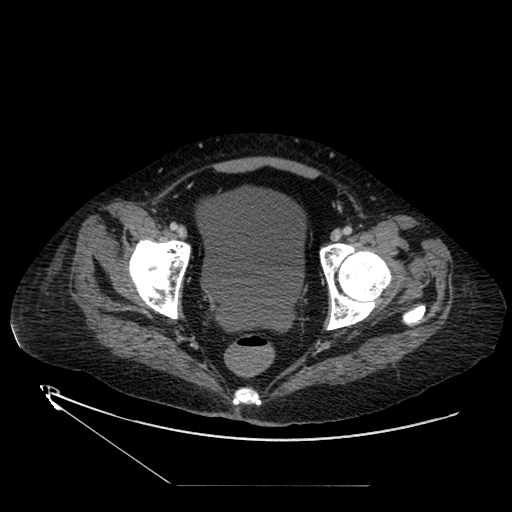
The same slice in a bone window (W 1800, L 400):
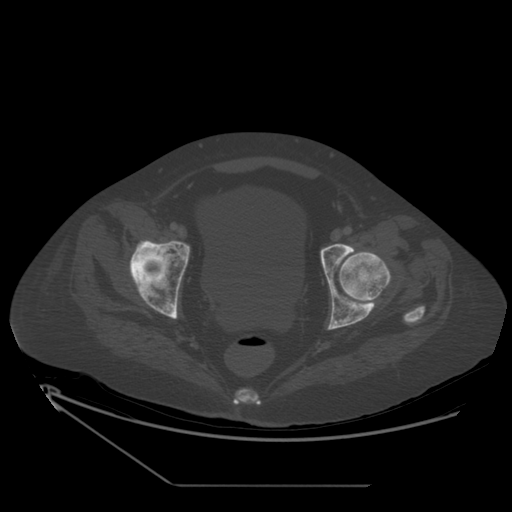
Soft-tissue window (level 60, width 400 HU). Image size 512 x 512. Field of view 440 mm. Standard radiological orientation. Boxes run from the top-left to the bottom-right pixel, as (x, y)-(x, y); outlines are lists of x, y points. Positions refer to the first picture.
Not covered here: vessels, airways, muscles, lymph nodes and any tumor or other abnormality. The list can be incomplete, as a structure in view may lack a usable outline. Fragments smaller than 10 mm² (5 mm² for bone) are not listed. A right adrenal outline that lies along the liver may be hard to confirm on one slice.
CT, axial slice, 16 y, boy, IV and oral contrast given.
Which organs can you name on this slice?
Rectum and left femoral head.
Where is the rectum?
Outline (253, 333) (259, 334) (269, 341) (274, 350) (273, 357) (269, 365) (262, 372) (251, 377) (242, 377) (227, 367) (224, 361) (224, 355) (234, 340) (241, 336); 12.4 cm².
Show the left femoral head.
Outline (359, 252) (370, 252) (375, 254) (383, 261) (391, 275) (383, 292) (368, 300) (360, 300) (350, 296) (343, 289) (339, 280) (339, 271) (344, 261); outline (419, 304) (422, 304) (425, 307) (423, 315) (413, 322) (407, 322) (403, 318) (404, 313) (413, 306); 16.6 cm².
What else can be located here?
- Other bones: outline (142, 239) (151, 239) (157, 243) (169, 242) (174, 239) (190, 247) (187, 265) (178, 290) (178, 316) (175, 319) (150, 307) (139, 296) (129, 274) (131, 255) with a hole (152, 262) (159, 267) (156, 272) (147, 270) (147, 265); outline (242, 388) (249, 389) (256, 393) (260, 403) (257, 404) (254, 402) (240, 402) (235, 404) (233, 402) (235, 394) (238, 390); outline (335, 243) (351, 245) (355, 251) (335, 267) (336, 270) (333, 273) (333, 282) (337, 291) (340, 294) (344, 291) (346, 293) (344, 296) (349, 300) (368, 301) (374, 299) (376, 304) (363, 319) (348, 326) (327, 329) (331, 311) (331, 297) (320, 260) (320, 250) (323, 247)
- Skin surface: outline (242, 132) (297, 136) (344, 154) (465, 249) (491, 275) (505, 301) (499, 333) (490, 353) (469, 369) (380, 411) (344, 421) (265, 429) (241, 421) (201, 417) (126, 395) (79, 371) (44, 363) (20, 347) (10, 322) (14, 293) (34, 258) (74, 212) (101, 191) (186, 144) (211, 136)